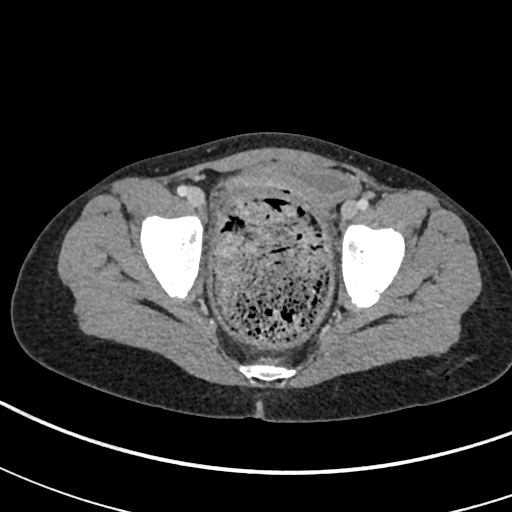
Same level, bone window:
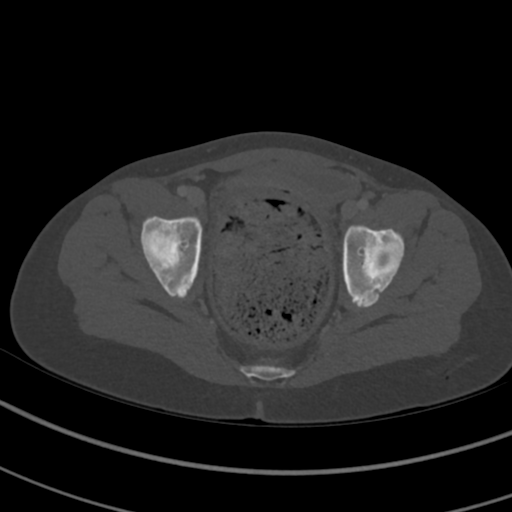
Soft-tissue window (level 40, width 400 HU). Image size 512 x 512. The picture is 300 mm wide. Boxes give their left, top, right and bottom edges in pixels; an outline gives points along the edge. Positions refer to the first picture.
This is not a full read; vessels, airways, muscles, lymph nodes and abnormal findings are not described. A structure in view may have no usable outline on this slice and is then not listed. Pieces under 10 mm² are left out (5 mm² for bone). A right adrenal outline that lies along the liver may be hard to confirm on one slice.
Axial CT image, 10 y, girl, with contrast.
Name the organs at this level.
Rectum and urinary bladder.
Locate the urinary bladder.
Outline (262, 163) (279, 163) (338, 170) (356, 178) (361, 188) (357, 193) (346, 199) (338, 201) (328, 200) (286, 179) (270, 175) (253, 174) (248, 171) (250, 167).
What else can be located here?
- Rectum: outline (262, 185) (287, 188) (299, 195) (324, 224) (331, 244) (335, 270) (333, 299) (317, 329) (304, 343) (294, 348) (255, 349) (235, 341) (216, 322) (207, 298) (207, 236) (214, 204) (231, 190)
- Bones: outline (155, 215) (166, 219) (195, 216) (202, 227) (197, 274) (182, 298) (168, 294) (143, 253) (140, 241) (142, 223) (148, 217); left=240, top=365, right=294, bottom=379; outline (351, 225) (364, 225) (376, 230) (391, 228) (400, 234) (404, 243) (403, 256) (395, 275) (379, 294) (377, 301) (367, 307) (358, 307) (352, 302) (343, 278) (343, 239)
- Skin surface: outline (252, 132) (311, 136) (395, 164) (423, 177) (468, 211) (510, 260) (510, 371) (481, 389) (432, 405) (347, 421) (275, 423) (257, 419) (203, 419) (139, 405) (62, 377) (25, 353) (12, 329) (12, 294) (26, 255) (57, 213) (124, 166)